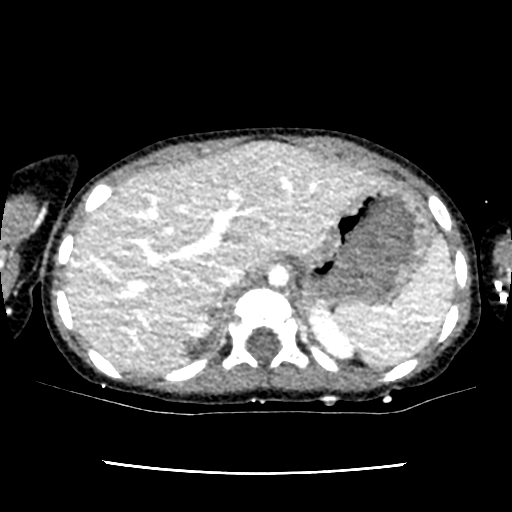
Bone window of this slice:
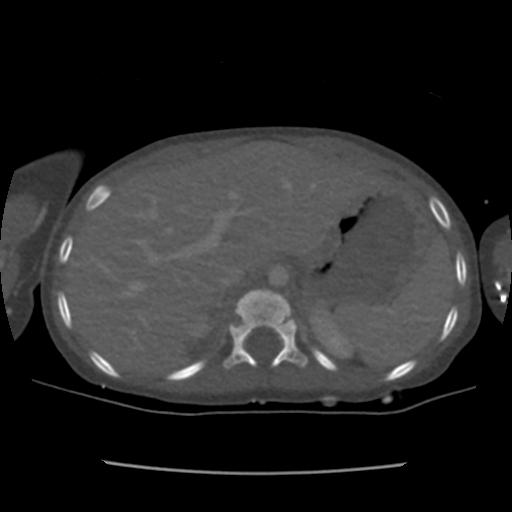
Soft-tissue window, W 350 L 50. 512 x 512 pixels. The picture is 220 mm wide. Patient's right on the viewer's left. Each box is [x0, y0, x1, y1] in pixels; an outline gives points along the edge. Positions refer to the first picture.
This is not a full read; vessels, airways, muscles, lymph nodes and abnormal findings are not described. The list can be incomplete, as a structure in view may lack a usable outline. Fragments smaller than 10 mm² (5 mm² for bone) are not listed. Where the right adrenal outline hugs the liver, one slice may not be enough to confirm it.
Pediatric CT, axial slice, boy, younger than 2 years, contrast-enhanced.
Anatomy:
[{"structure": "liver", "location": ["outline 257,140 287,143 319,154 354,160 381,173 389,183 369,187 350,198 338,210 316,248 273,258 240,277 194,312 182,327 187,354 178,366 137,373 114,365 84,339 68,302 66,269 81,227 111,196 115,187 135,173 211,156"]},
{"structure": "right kidney", "location": ["outline 199,311 212,311 214,313 213,317 215,321 211,331 207,336 196,343 190,343 185,336 184,326 186,322"]},
{"structure": "right adrenal gland", "location": ["[210, 294, 222, 318]"]},
{"structure": "spinal canal", "location": ["outline 258,328 271,329 277,336 280,343 279,351 270,361 264,364 259,362 245,347 246,341 250,333"]},
{"structure": "stomach", "location": ["outline 387,185 405,189 422,205 432,230 427,247 406,283 385,304 372,306 344,302 330,307 310,286 302,284 299,258 320,246 335,217 351,199 367,190"]},
{"structure": "left adrenal gland", "location": ["[303, 287, 316, 310]"]},
{"structure": "left kidney", "location": ["outline 319,299 325,303 333,320 352,345 354,353 350,358 340,359 333,356 322,346 314,335 309,323 309,313 314,303"]},
{"structure": "spleen", "location": ["outline 435,232 445,239 455,278 454,295 445,318 434,337 420,351 385,369 372,369 362,360 334,319 334,311 344,304 380,308 391,302 413,276"]},
{"structure": "skeleton", "location": ["[57, 291, 72, 328]", "[58, 235, 73, 263]", "[85, 184, 111, 211]", "[89, 350, 120, 377]", "[166, 359, 206, 381]", "outline 264,288 281,294 287,300 292,310 290,317 297,324 294,336 295,345 307,358 307,363 304,367 300,367 295,363 283,360 273,367 272,360 283,346 278,334 271,327 261,325 255,327 244,341 244,348 256,361 256,365 252,366 243,361 227,369 223,366 223,362 231,354 233,348 233,339 228,326 231,323 240,324 242,319 234,312 235,304 250,290", "[311, 347, 337, 371]", "[384, 360, 417, 381]", "[428, 196, 451, 230]", "[439, 306, 458, 341]", "[455, 251, 467, 287]"]},
{"structure": "outer skin contour", "location": ["outline 262,126 323,128 360,136 418,166 447,193 474,227 510,224 510,301 481,320 467,342 436,377 421,385 401,389 394,395 383,395 362,403 344,397 329,397 319,401 306,399 296,403 268,402 261,405 180,405 92,383 66,360 41,322 35,319 15,321 1,306 4,302 0,282 0,229 4,208 1,204 16,175 25,166 42,158 65,156 84,171 93,172 145,146 174,136"]}]